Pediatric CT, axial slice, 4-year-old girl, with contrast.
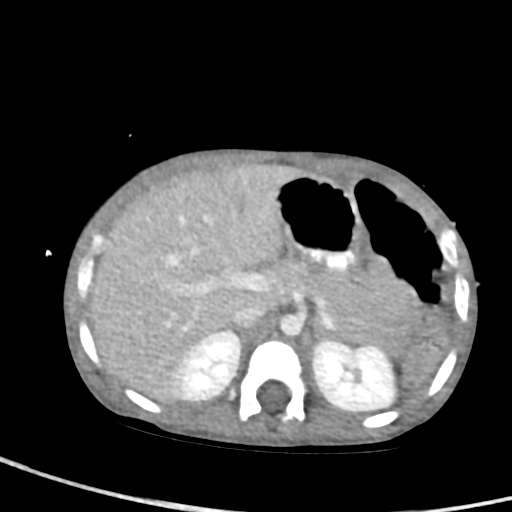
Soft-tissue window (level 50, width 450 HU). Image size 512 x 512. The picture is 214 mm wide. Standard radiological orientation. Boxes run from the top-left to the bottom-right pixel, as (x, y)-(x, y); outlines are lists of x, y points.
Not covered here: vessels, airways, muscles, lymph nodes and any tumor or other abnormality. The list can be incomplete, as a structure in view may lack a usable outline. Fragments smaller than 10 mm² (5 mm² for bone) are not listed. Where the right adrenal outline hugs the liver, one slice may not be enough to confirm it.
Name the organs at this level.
Spinal canal, liver, stomach, pancreas, small intestine, large intestine, left adrenal gland, right kidney and left kidney.
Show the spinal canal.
At (257, 380)-(288, 410).
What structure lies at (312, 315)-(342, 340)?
Left adrenal gland.
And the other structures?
Liver: outline (256, 164) (279, 164) (305, 170) (282, 179) (272, 196) (277, 224) (303, 264) (303, 286) (292, 291) (286, 300) (251, 325) (228, 323) (197, 338) (179, 356) (169, 375) (167, 390) (176, 403) (160, 405) (117, 379) (103, 364) (96, 347) (89, 306) (106, 244) (123, 214) (136, 201) (160, 186) (194, 172)
Stomach: outline (303, 174) (322, 176) (348, 190) (363, 239) (363, 259) (359, 267) (351, 270) (318, 267) (301, 255) (287, 239) (274, 210) (274, 194) (282, 181)
Pancreas: outline (309, 275) (314, 275) (335, 297) (360, 317) (386, 328) (407, 328) (409, 330) (408, 344) (401, 360) (399, 362) (395, 361) (384, 349) (376, 344) (364, 344) (345, 338) (334, 324) (323, 298) (316, 293) (308, 291) (307, 277)
Small intestine: outline (369, 255) (419, 308) (421, 325) (410, 345) (411, 332) (408, 327) (391, 327) (361, 315) (337, 296) (317, 274) (319, 269) (337, 273) (354, 272) (363, 266)
Large intestine: outline (361, 175) (372, 176) (389, 185) (423, 215) (437, 236) (451, 279) (451, 323) (447, 348) (426, 386) (410, 398) (402, 392) (400, 375) (424, 323) (423, 313) (417, 302) (367, 247) (351, 192) (352, 182)
Right kidney: outline (225, 330) (234, 332) (240, 342) (238, 366) (228, 385) (219, 394) (207, 399) (195, 401) (175, 399) (170, 392) (169, 383) (179, 360) (191, 346) (206, 335)
Left kidney: outline (322, 340) (339, 342) (352, 349) (362, 345) (381, 348) (389, 357) (395, 372) (397, 401) (383, 409) (362, 412) (346, 411) (331, 405) (316, 383) (312, 366) (313, 346)
Bones: (78, 260)-(93, 296); (80, 323)-(98, 362); (93, 235)-(103, 248); (126, 390)-(160, 412); outline (269, 341) (279, 341) (288, 345) (297, 356) (300, 366) (299, 377) (304, 388) (302, 398) (304, 417) (301, 420) (296, 417) (285, 421) (283, 419) (287, 414) (286, 408) (292, 398) (292, 392) (283, 381) (275, 378) (265, 380) (256, 390) (255, 396) (260, 410) (245, 420) (240, 417) (241, 384) (248, 372) (252, 354) (258, 346); (364, 411)-(397, 427); (428, 352)-(455, 395); (440, 230)-(457, 265); (454, 276)-(468, 320)
Skin surface: outline (212, 148) (324, 151) (361, 157) (413, 181) (448, 216) (471, 258) (477, 282) (478, 311) (471, 350) (462, 374) (446, 401) (431, 417) (410, 431) (377, 444) (255, 447) (167, 432) (114, 413) (90, 392) (70, 353) (63, 318) (64, 278) (78, 234) (102, 199) (134, 171) (167, 156)